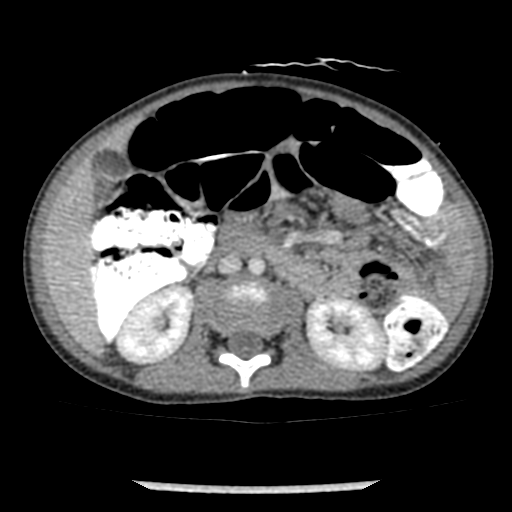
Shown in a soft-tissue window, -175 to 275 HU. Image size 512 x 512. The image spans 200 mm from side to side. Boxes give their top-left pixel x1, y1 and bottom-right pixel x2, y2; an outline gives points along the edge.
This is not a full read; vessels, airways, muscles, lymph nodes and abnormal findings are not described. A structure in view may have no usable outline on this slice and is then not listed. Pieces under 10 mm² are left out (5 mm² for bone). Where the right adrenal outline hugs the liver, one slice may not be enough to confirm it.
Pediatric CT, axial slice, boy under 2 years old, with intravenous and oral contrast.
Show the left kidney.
Outline [325, 298, 353, 300, 366, 308, 378, 321, 386, 337, 387, 349, 383, 360, 376, 367, 366, 371, 343, 369, 328, 363, 313, 350, 308, 339, 306, 315, 314, 302]; about 7.2 cm² on this slice.
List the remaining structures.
Liver: outline [84, 159, 87, 160, 87, 176, 93, 196, 88, 230, 90, 281, 97, 327, 104, 347, 102, 356, 80, 345, 64, 325, 50, 295, 44, 268, 44, 239, 50, 213, 67, 180]; x1=103 y1=117 x2=139 y2=151; about 11.5 cm² on this slice
Gallbladder: x1=89 y1=148 x2=125 y2=193; about 2.0 cm² on this slice
Large intestine: outline [252, 84, 286, 86, 301, 93, 303, 104, 293, 131, 282, 143, 267, 151, 236, 152, 182, 161, 161, 173, 163, 185, 178, 202, 193, 209, 220, 213, 221, 223, 215, 244, 205, 261, 187, 268, 185, 279, 158, 287, 133, 303, 107, 344, 99, 324, 92, 278, 94, 249, 91, 233, 98, 207, 128, 176, 126, 148, 133, 131, 153, 110, 174, 97, 198, 90]; outline [368, 257, 383, 258, 400, 266, 408, 277, 411, 292, 437, 308, 448, 322, 445, 334, 433, 349, 403, 371, 392, 371, 387, 365, 390, 343, 383, 322, 385, 317, 372, 311, 355, 294, 358, 266]; about 44.7 cm² on this slice
Right kidney: outline [173, 285, 187, 287, 193, 297, 189, 325, 183, 342, 170, 355, 159, 361, 148, 364, 129, 361, 116, 347, 122, 322, 139, 301]; about 6.7 cm² on this slice
Small intestine: outline [309, 97, 327, 98, 351, 106, 404, 136, 420, 149, 443, 182, 467, 226, 474, 253, 471, 284, 453, 321, 412, 287, 407, 266, 421, 264, 433, 257, 443, 258, 444, 255, 422, 243, 389, 214, 389, 209, 402, 205, 396, 200, 370, 205, 370, 220, 363, 225, 355, 225, 333, 215, 329, 194, 316, 189, 272, 201, 255, 215, 253, 221, 267, 234, 266, 240, 230, 236, 219, 241, 224, 225, 223, 213, 219, 209, 199, 209, 183, 203, 162, 179, 165, 172, 185, 162, 273, 151, 292, 137]; outline [324, 248, 342, 252, 360, 250, 375, 252, 362, 257, 355, 266, 352, 296, 329, 295, 308, 299, 294, 285, 277, 276, 276, 267, 281, 265, 288, 256, 297, 253, 306, 255, 325, 272, 330, 271, 333, 267, 320, 257]; about 44.0 cm² on this slice
Duodenum: outline [234, 238, 252, 239, 275, 246, 283, 252, 284, 259, 279, 263, 275, 263, 253, 251, 233, 248, 227, 250, 219, 258, 214, 269, 210, 273, 206, 273, 205, 270, 208, 262, 218, 246, 224, 241]; about 1.6 cm² on this slice
Skeleton: outline [223, 353, 231, 353, 244, 361, 247, 361, 259, 354, 266, 354, 269, 356, 270, 361, 266, 365, 258, 367, 250, 375, 247, 386, 243, 387, 241, 384, 241, 378, 239, 373, 230, 365, 222, 363, 219, 360, 220, 355]; x1=233 y1=286 x2=264 y2=300
Outer skin contour: outline [243, 75, 312, 79, 391, 110, 443, 152, 473, 193, 491, 240, 493, 267, 489, 296, 481, 319, 463, 351, 440, 376, 424, 387, 399, 397, 374, 401, 254, 399, 192, 406, 151, 404, 118, 394, 83, 377, 56, 354, 40, 332, 24, 285, 23, 244, 36, 196, 57, 161, 87, 131, 137, 101, 205, 78]